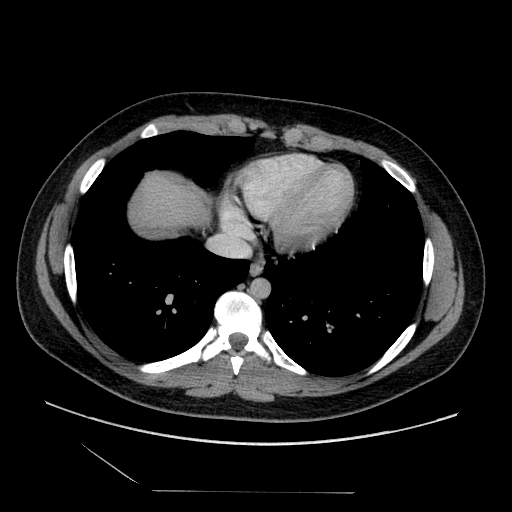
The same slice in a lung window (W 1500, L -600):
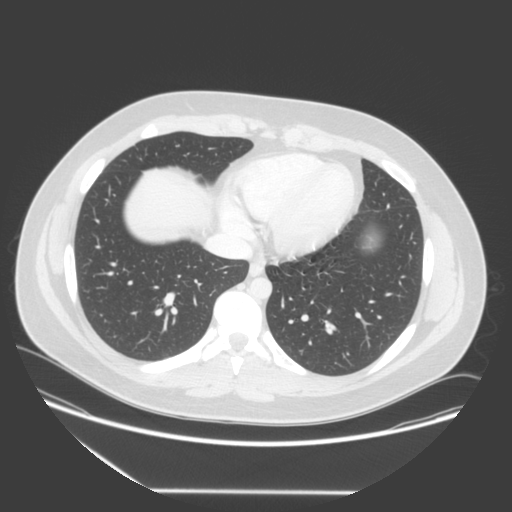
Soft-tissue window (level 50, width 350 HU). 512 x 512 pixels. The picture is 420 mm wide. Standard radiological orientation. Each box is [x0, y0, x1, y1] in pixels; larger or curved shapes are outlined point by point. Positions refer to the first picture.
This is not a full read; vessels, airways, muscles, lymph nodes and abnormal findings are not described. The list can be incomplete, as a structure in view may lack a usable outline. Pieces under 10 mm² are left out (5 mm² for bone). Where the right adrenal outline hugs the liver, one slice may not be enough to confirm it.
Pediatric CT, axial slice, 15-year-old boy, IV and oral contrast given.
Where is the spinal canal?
Outline 235,332 243,333 248,339 247,343 240,348 235,348 228,342 228,337.
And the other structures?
- Right lung: outline 179,131 247,138 253,146 232,161 212,185 200,184 192,173 179,167 154,167 144,171 125,201 123,215 129,231 145,242 163,243 189,238 216,256 246,260 249,268 242,281 217,297 209,325 196,343 170,357 143,361 113,349 88,322 78,298 74,232 86,193 111,160 141,140 with a hole 170,292 174,294 174,301 167,306 163,298
- Liver: outline 150,175 165,176 186,186 197,199 201,212 200,218 196,222 175,226 155,226 139,221 134,214 134,200 143,183
- Heart: outline 282,153 308,153 342,164 353,176 355,198 344,222 324,241 300,253 278,255 223,232 219,227 217,210 222,189 233,172 255,160
- Esophagus: outline 253,261 259,261 262,263 262,271 254,276 250,274 249,271
- Left lung: outline 363,159 384,170 415,201 423,230 421,289 409,322 374,361 346,375 322,375 297,363 270,331 266,303 272,293 272,283 264,268 268,264 276,266 279,262 314,252 352,219 364,191 with a hole 327,320 336,327 330,334 325,330
- Skeleton: outline 68,246 71,247 75,274 75,292 73,298 68,290 64,268 64,254; outline 100,160 103,163 101,170 91,184 84,191 82,191 80,187 86,173 96,162; [142, 125, 156, 136]; outline 210,329 215,330 215,333 212,338 202,346 200,355 197,360 185,363 163,372 150,373 142,369 144,366 148,364 167,360 189,350 195,346; outline 229,292 240,292 247,295 259,308 259,331 256,340 267,352 269,359 260,356 254,351 245,349 248,337 240,331 232,332 228,336 230,347 220,350 209,359 203,358 202,355 205,349 219,337 218,328 221,324 215,315 216,304 224,294; [231, 356, 242, 373]; outline 266,332 269,333 280,349 291,360 304,370 304,373 300,374 292,371 278,364 275,361 272,351 264,341 264,336; outline 412,325 414,326 414,330 406,344 389,361 374,371 371,371 403,332; outline 384,160 393,163 406,173 413,183 413,190 410,190 389,173 382,165 382,162; outline 428,241 430,242 433,250 433,266 431,276 429,280 426,282 424,279 423,270 424,251
- Outer skin contour: outline 175,92 228,92 336,106 380,120 412,140 434,161 457,192 471,218 483,256 483,305 473,335 458,360 442,375 418,389 363,413 316,423 269,425 195,419 139,407 90,383 39,347 22,321 16,295 18,250 36,195 61,160 100,123 137,102